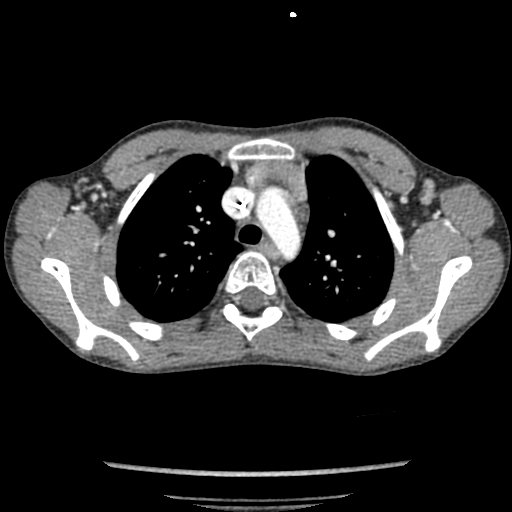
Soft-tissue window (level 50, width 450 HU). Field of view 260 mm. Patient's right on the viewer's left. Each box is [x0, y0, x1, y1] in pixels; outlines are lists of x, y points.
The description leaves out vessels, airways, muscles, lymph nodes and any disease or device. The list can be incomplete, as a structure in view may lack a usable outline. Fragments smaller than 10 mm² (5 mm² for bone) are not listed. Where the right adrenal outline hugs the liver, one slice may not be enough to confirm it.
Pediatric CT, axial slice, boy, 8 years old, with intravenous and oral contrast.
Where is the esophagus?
At [262, 245, 275, 256].
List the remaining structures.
Right lung: outline 194,155 210,158 231,173 219,205 233,223 233,241 241,249 233,256 211,298 202,307 187,317 159,321 142,313 122,292 117,274 118,243 128,218 149,188 178,161 with a hole 187,223 197,225 200,232 194,235
Spinal canal: outline 250,287 257,289 263,297 261,306 256,311 249,311 245,309 240,303 240,296 243,291 246,288
Thymus: outline 261,162 281,162 290,163 298,166 301,170 303,177 305,198 303,200 299,199 290,190 288,185 277,177 268,178 259,186 253,186 248,184 246,180 248,173 256,164
Left lung: outline 322,156 338,158 355,173 375,205 393,255 391,276 381,300 366,311 346,315 338,321 315,317 301,307 292,298 280,274 284,267 297,259 304,246 311,214 306,169 313,160 with a hole 328,227 336,231 333,238 325,233 with a hole 317,249 335,257 343,270 337,272 330,268 315,252
Bones: outline 47,257 58,259 68,267 72,297 83,315 94,325 126,340 136,351 138,355 137,359 133,360 123,346 113,338 103,334 98,334 93,338 93,343 90,349 81,348 76,343 79,335 77,318 60,283 41,267 41,261; [104, 277, 119, 306]; outline 148,174 152,174 153,176 151,182 123,221 119,221 118,218 125,203 139,183; outline 133,322 147,322 157,325 160,328 159,338 151,340 143,337 131,327 130,324; outline 227,304 232,304 239,312 239,315 245,318 260,318 266,308 268,307 277,307 280,309 281,316 274,323 265,328 262,328 256,332 251,339 248,339 246,335 237,326 228,320 224,315 223,310; outline 248,252 257,252 261,254 267,261 273,277 273,293 266,293 255,285 247,285 233,293 226,289 228,278 234,264 240,256; outline 259,139 270,139 287,144 293,149 293,156 285,163 281,163 269,158 245,158 240,159 237,163 232,163 230,161 228,153 234,146; [328, 324, 355, 340]; outline 461,256 469,257 472,264 470,268 454,282 439,313 436,326 437,336 440,341 439,345 432,351 428,351 426,349 427,334 422,330 409,331 393,339 368,360 365,354 371,347 390,334 414,324 431,311 435,305 443,267 450,260; [373, 299, 395, 325]; outline 376,193 380,194 387,204 388,209 395,223 400,229 399,234 403,242 403,249 401,253 394,243 382,217 375,198
Skin surface: outline 320,117 353,118 383,130 424,161 479,185 494,199 510,223 510,277 483,316 438,357 406,369 368,376 268,365 154,374 124,372 97,365 69,350 25,305 14,289 1,261 1,233 14,202 34,182 80,168 126,135 156,122 191,120 233,126 268,126